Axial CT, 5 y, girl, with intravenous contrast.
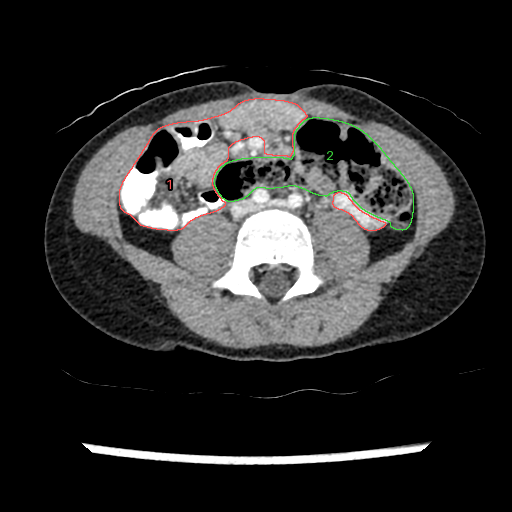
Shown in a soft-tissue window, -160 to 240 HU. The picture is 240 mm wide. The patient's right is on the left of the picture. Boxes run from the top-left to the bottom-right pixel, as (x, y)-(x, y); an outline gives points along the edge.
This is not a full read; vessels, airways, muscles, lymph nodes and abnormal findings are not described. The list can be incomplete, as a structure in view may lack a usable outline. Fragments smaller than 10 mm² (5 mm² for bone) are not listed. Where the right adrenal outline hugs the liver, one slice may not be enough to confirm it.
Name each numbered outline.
1: small intestine
2: large intestine
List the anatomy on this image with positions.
Small intestine: outline (254, 98) (292, 102) (307, 115) (293, 131) (290, 156) (264, 153) (264, 141) (258, 136) (233, 143) (228, 148) (227, 160) (217, 168) (212, 179) (213, 187) (225, 205) (196, 217) (181, 229) (140, 225) (120, 208) (122, 181) (158, 128) (217, 116) (244, 100); outline (337, 192) (346, 194) (360, 210) (374, 218) (385, 222) (386, 224) (383, 227) (376, 230) (364, 229) (357, 223) (350, 214) (333, 206) (333, 195)
Large intestine: outline (312, 117) (351, 124) (381, 148) (407, 180) (413, 193) (412, 218) (406, 229) (391, 227) (388, 221) (365, 211) (341, 190) (325, 196) (289, 185) (257, 187) (244, 198) (234, 201) (221, 197) (214, 185) (216, 172) (221, 166) (241, 158) (290, 159) (294, 154) (296, 129)
Bones: outline (267, 210) (287, 212) (300, 219) (307, 228) (313, 252) (311, 269) (320, 280) (312, 292) (283, 298) (300, 276) (299, 268) (287, 262) (262, 262) (249, 268) (248, 278) (260, 297) (236, 294) (227, 287) (214, 285) (232, 267) (237, 237) (245, 221)
Skin surface: outline (215, 80) (232, 80) (269, 92) (287, 92) (326, 83) (352, 86) (384, 102) (434, 141) (463, 175) (483, 223) (483, 262) (463, 302) (444, 320) (412, 337) (324, 357) (283, 362) (238, 361) (193, 352) (141, 348) (107, 335) (80, 316) (57, 289) (45, 253) (48, 207) (64, 169) (93, 136) (138, 104) (170, 90)